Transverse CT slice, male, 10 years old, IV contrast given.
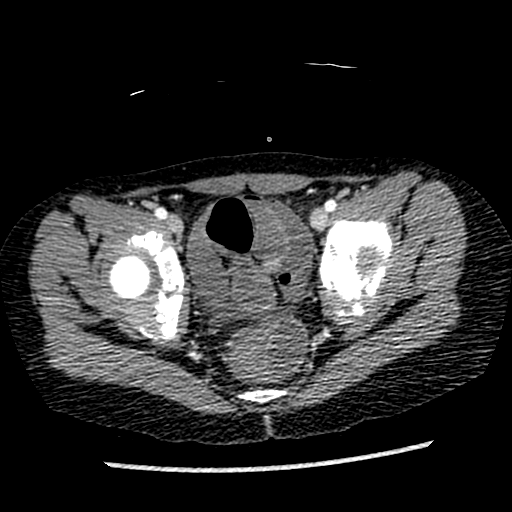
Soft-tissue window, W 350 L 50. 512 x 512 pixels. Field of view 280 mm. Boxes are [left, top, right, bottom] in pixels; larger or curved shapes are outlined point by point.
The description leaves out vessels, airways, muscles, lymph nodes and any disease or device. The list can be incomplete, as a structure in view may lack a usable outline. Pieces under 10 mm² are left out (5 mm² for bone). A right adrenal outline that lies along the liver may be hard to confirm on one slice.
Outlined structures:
Head of the right femur: outline 126,257 137,258 143,263 147,270 147,282 143,290 136,296 129,298 119,296 114,291 111,284 111,275 114,266 121,259
Small bowel: outline 203,213 202,233 225,267 232,305 236,315 236,320 224,328 217,328 212,324 203,300 191,279 187,262 187,244 190,231; outline 244,194 270,197 298,210 312,235 313,258 309,281 302,304 296,310 287,308 274,278 253,255 256,225 251,210 242,197
Large bowel: outline 229,195 240,198 250,213 254,226 251,258 267,275 275,291 275,310 273,315 267,318 247,320 237,311 231,289 229,261 211,245 204,232 205,219 211,206 219,198
Rectum: outline 281,316 295,317 307,329 307,354 298,372 289,381 277,385 248,385 238,381 231,374 225,359 226,341 241,325
Remaining bones: outline 152,231 161,236 163,242 173,250 182,273 181,306 178,311 176,330 174,335 169,338 164,337 156,319 159,311 155,306 160,301 157,294 162,292 161,286 163,279 155,257 143,247 138,247 129,241 135,235 143,236; outline 259,390 280,390 285,392 277,397 262,402 239,397 240,395 247,392 255,392; outline 340,221 382,223 390,240 387,250 373,262 380,274 379,286 372,295 364,292 356,303 344,299 337,290 324,286 320,273 327,236 332,227
Body surface (skin): outline 263,151 334,158 412,158 461,178 480,193 510,230 511,239 510,298 495,344 480,374 453,393 398,417 369,421 333,435 301,440 279,439 247,447 166,444 136,433 82,421 49,405 26,368 1,298 1,240 15,223 36,204 87,178 141,172 212,156